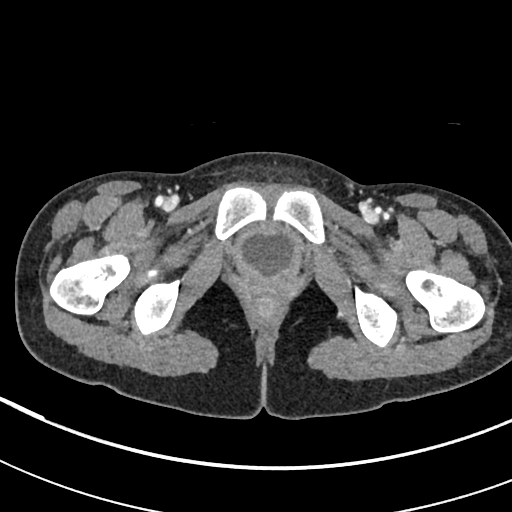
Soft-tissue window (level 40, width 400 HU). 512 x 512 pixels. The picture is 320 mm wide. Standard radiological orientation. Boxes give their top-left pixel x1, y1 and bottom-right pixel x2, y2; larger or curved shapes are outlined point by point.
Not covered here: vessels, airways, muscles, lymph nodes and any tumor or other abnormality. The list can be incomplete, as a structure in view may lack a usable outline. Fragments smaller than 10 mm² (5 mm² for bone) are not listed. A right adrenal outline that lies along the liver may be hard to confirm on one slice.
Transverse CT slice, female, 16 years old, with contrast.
Anatomy:
Right proximal femur: outline [113, 255, 124, 255, 127, 258, 129, 272, 117, 286, 106, 293, 102, 306, 95, 313, 73, 313, 61, 307, 51, 297, 50, 286, 60, 270, 80, 262]. Urinary bladder at outline [257, 222, 284, 223, 295, 228, 301, 236, 302, 257, 297, 273, 293, 277, 284, 281, 265, 282, 250, 279, 237, 270, 234, 260, 235, 237, 241, 229]. Rectum: x1=250 y1=296 x2=278 y2=323. Left proximal femur: outline [411, 270, 426, 271, 450, 278, 475, 290, 484, 303, 483, 315, 474, 325, 461, 331, 435, 330, 430, 324, 427, 309, 415, 298, 406, 284, 407, 274]. Other bones at x1=134 y1=280 x2=179 y2=334; x1=215 y1=188 x2=265 y2=240; x1=274 y1=191 x2=324 y2=244; x1=355 y1=288 x2=396 y2=346. Outer skin contour at outline [242, 152, 284, 152, 303, 156, 364, 184, 412, 182, 433, 186, 466, 198, 484, 210, 510, 235, 511, 240, 510, 364, 446, 393, 394, 402, 356, 415, 280, 419, 260, 414, 245, 419, 221, 419, 143, 403, 103, 387, 81, 383, 47, 367, 28, 350, 18, 331, 14, 310, 16, 262, 28, 227, 50, 200, 69, 186, 101, 174, 124, 170, 176, 173].